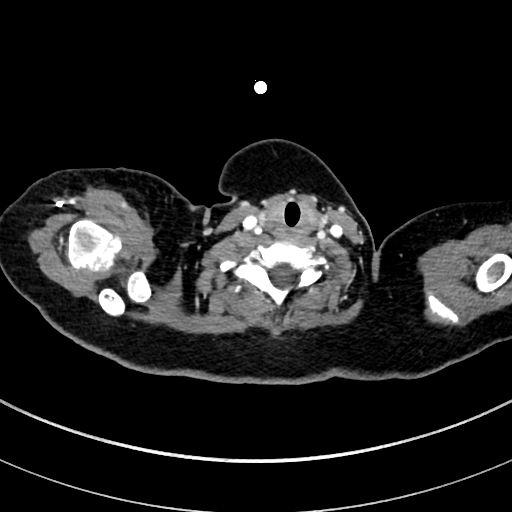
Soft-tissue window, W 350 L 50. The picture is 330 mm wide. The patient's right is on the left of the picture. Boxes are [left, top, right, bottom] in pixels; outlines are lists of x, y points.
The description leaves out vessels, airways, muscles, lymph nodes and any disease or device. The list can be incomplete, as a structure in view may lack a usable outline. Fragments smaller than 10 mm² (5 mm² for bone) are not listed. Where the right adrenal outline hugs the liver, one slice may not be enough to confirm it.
Transverse CT slice, boy aged 13, contrast given.
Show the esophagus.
At [279, 227, 299, 239].
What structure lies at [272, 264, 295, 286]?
Spinal canal.
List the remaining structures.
- Skeleton: [68, 220, 120, 268]; [99, 290, 123, 314]; [128, 272, 149, 301]; [221, 262, 233, 270]; outline 247,259 252,264 262,267 265,270 270,283 275,288 286,293 281,301 277,302 269,293 259,288 245,278 240,277 236,273 237,269 243,265; outline 275,243 287,243 300,248 305,248 313,260 323,259 324,261 322,263 316,263 311,267 314,271 320,274 319,276 308,285 302,285 300,283 300,278 303,272 303,269 301,267 296,267 288,261 277,261 270,266 264,265 262,263 262,257 259,248 267,248; outline 431,296 450,310 456,316 456,319 453,320 433,310 429,301 429,298; [476, 254, 511, 291]
- Outer skin contour: outline 273,138 295,142 319,157 344,186 378,237 439,206 510,199 510,340 413,379 364,381 336,378 299,385 263,385 154,375 129,369 78,345 56,330 1,274 1,210 40,178 71,168 131,168 159,176 190,200 208,204 218,198 220,174 228,159 251,143